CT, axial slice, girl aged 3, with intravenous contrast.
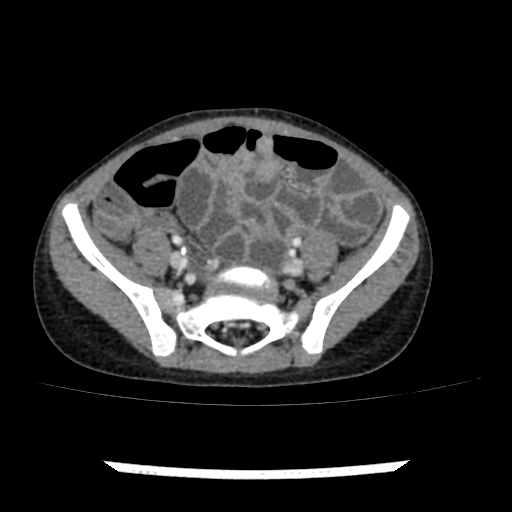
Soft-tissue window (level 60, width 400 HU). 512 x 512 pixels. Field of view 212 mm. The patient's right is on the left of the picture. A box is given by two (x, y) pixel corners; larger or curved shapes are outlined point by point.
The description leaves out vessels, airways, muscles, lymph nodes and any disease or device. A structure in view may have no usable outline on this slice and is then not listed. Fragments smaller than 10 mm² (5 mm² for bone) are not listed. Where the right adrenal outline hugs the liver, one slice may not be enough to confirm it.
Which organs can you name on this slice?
Large intestine and small intestine.
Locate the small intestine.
Outline (228, 125) (306, 136) (332, 146) (361, 173) (381, 199) (383, 214) (374, 232) (357, 246) (344, 245) (325, 231) (314, 230) (298, 235) (293, 239) (279, 273) (244, 260) (222, 261) (208, 243) (181, 220) (177, 186) (181, 176) (199, 157) (204, 135); 35.6 cm².
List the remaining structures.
Large intestine: outline (188, 137) (198, 138) (201, 149) (177, 178) (174, 204) (169, 209) (152, 210) (173, 216) (177, 228) (172, 232) (140, 230) (120, 241) (101, 232) (92, 220) (94, 198) (105, 182) (116, 185) (112, 176) (124, 160) (141, 146); 11.8 cm²
Bones: outline (69, 203) (77, 206) (82, 223) (100, 253) (123, 276) (152, 290) (160, 310) (161, 319) (175, 334) (174, 348) (167, 355) (154, 353) (148, 329) (133, 302) (114, 282) (92, 264) (76, 245) (62, 214) (62, 210); outline (222, 295) (246, 298) (260, 306) (270, 304) (284, 316) (284, 324) (293, 313) (297, 315) (297, 320) (282, 337) (247, 353) (242, 353) (242, 351) (261, 341) (269, 333) (270, 327) (264, 322) (251, 318) (232, 318) (214, 321) (204, 328) (204, 333) (214, 341) (234, 349) (234, 355) (225, 353) (201, 340) (187, 337) (178, 323) (178, 314) (200, 306) (211, 297); (220, 267)-(268, 285); outline (395, 205) (400, 206) (409, 217) (396, 248) (378, 268) (355, 286) (340, 302) (325, 329) (321, 350) (317, 353) (309, 353) (303, 347) (302, 336) (312, 320) (316, 304) (322, 298) (343, 287) (371, 258) (384, 238)
Skin surface: outline (247, 108) (282, 110) (320, 125) (374, 158) (412, 194) (429, 235) (432, 275) (421, 319) (407, 345) (388, 363) (364, 375) (276, 388) (205, 388) (132, 380) (94, 371) (67, 357) (42, 326) (32, 281) (36, 245) (57, 198) (88, 168) (164, 120) (192, 111)